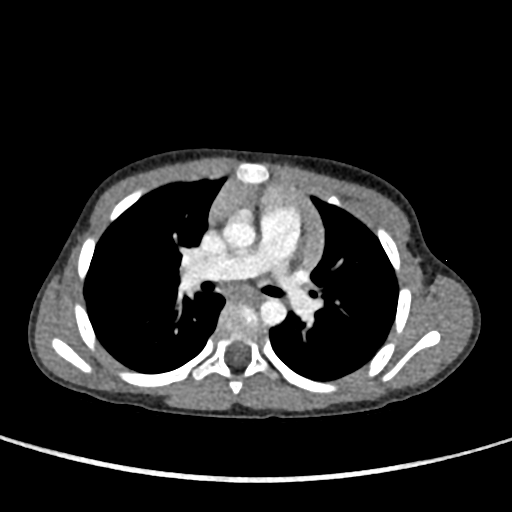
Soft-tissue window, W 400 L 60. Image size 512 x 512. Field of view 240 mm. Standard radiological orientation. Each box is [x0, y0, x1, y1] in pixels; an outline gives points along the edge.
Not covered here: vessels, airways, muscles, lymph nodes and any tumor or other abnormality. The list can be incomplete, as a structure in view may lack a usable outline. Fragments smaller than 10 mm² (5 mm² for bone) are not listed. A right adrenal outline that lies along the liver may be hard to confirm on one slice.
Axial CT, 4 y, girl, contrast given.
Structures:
Spinal canal: [227, 345, 248, 368]
Right lung: outline 203,181 220,185 209,204 207,225 199,240 195,244 183,245 178,232 175,229 171,232 171,239 181,256 177,266 175,300 169,311 173,315 165,323 172,325 175,337 180,332 184,300 193,303 199,294 218,294 223,304 203,346 190,359 166,371 139,371 123,363 105,347 90,320 84,287 94,252 106,231 140,199 165,186
Left lung: outline 317,201 342,210 377,239 397,285 395,313 385,338 366,361 330,379 316,379 295,371 279,357 270,338 270,331 283,328 291,316 294,318 295,342 311,349 308,333 316,325 316,314 326,309 325,294 332,286 318,283 313,276 326,247 326,226 with a hole 341,255 344,256 342,266 325,275 with a hole 337,295 353,318 352,321 331,302
Thymus: outline 230,178 235,178 246,185 256,184 257,187 229,215 220,221 216,221 213,219 211,215 211,210 222,188; outline 299,192 306,196 316,210 321,220 323,229 323,245 321,255 316,264 311,268 305,267 303,263 307,241 307,229 304,212 296,198 296,194
Esophagus: [226, 282, 261, 306]
Bones: outline 54,339 58,339 66,344 89,366 90,370 86,372 61,356 52,345 52,341; outline 77,305 84,310 91,325 94,335 93,348 87,345 80,334 75,315 75,307; [78, 239, 94, 277]; outline 138,191 140,192 138,198 115,218 111,219 110,216 113,209 124,198; outline 209,340 211,340 212,342 211,351 193,366 183,379 178,381 173,381 168,384 160,386 139,386 126,381 121,375 123,373 153,375 170,372 181,367 196,357 204,349; outline 222,340 230,340 225,346 223,354 223,360 229,370 229,375 225,376 213,371 199,379 196,379 193,374 194,371 197,370 215,354 218,343; [230, 382, 241, 393]; [238, 164, 267, 182]; [242, 307, 256, 322]; [245, 341, 266, 375]; outline 266,341 269,342 274,354 293,372 313,382 333,386 334,389 328,392 316,392 291,383 285,378 264,352 264,346; [369, 344, 394, 375]; [379, 230, 399, 269]; outline 431,331 436,331 440,335 439,341 432,346 424,347 418,350 405,362 392,377 387,380 384,380 384,376 427,333; [396, 289, 410, 332]
Skin surface: outline 185,148 227,148 317,156 356,166 388,182 411,206 430,249 465,282 476,300 480,325 467,356 442,381 417,395 364,415 315,421 232,422 169,417 105,402 52,380 40,369 30,350 29,319 36,296 85,204 97,187 120,168 147,156